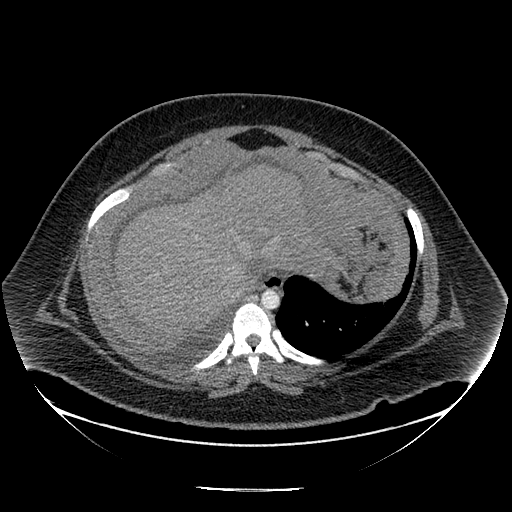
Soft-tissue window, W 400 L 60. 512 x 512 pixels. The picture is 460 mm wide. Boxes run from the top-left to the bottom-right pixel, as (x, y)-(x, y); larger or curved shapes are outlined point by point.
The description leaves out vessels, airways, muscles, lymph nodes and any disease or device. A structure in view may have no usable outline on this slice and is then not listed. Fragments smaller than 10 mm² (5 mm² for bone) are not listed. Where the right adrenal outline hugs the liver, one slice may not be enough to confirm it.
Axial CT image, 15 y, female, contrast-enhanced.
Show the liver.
Outline (259, 159) (273, 162) (304, 179) (306, 186) (298, 202) (300, 210) (316, 237) (332, 252) (341, 267) (325, 265) (317, 276) (265, 271) (260, 279) (263, 289) (228, 305) (184, 338) (172, 342) (152, 333) (134, 318) (117, 285) (114, 255) (123, 227) (140, 211) (190, 200) (226, 174).
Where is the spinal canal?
Outline (252, 333) (255, 333) (260, 337) (259, 342) (254, 346) (249, 345) (245, 340) (246, 336).
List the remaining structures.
Left lung: outline (293, 276) (302, 277) (307, 284) (315, 284) (339, 302) (353, 306) (383, 306) (399, 295) (408, 278) (410, 281) (403, 301) (377, 333) (347, 353) (319, 357) (289, 343) (277, 325) (277, 314) (285, 296) (285, 283)
Skeleton: outline (119, 190) (125, 190) (128, 193) (127, 198) (108, 209) (93, 225) (89, 227) (90, 219) (97, 206) (111, 194); outline (227, 333) (229, 333) (232, 336) (232, 343) (228, 346) (226, 350) (226, 355) (216, 363) (208, 367) (197, 368) (197, 364) (205, 359) (218, 346); outline (249, 303) (255, 304) (267, 316) (271, 327) (270, 339) (277, 348) (279, 346) (273, 336) (274, 331) (278, 331) (280, 336) (292, 347) (320, 362) (317, 364) (303, 363) (281, 352) (282, 360) (277, 361) (266, 352) (256, 353) (255, 350) (261, 338) (255, 333) (251, 333) (245, 339) (252, 352) (233, 355) (234, 318) (236, 312) (245, 304); outline (249, 356) (258, 357) (259, 360) (255, 374) (253, 373) (252, 368) (250, 366) (248, 360); outline (409, 209) (411, 209) (417, 215) (422, 227) (422, 236) (424, 241) (421, 252) (417, 244) (413, 226) (408, 217) (407, 212)
Outer skin contour: outline (224, 92) (298, 96) (351, 110) (390, 131) (422, 162) (494, 270) (507, 296) (492, 355) (473, 383) (443, 385) (399, 403) (381, 403) (365, 415) (335, 423) (297, 429) (231, 431) (169, 423) (130, 413) (25, 365) (9, 323) (2, 281) (68, 175) (99, 138) (133, 114) (177, 98)